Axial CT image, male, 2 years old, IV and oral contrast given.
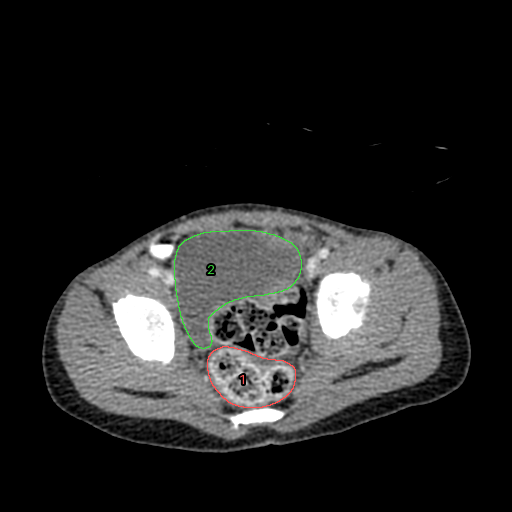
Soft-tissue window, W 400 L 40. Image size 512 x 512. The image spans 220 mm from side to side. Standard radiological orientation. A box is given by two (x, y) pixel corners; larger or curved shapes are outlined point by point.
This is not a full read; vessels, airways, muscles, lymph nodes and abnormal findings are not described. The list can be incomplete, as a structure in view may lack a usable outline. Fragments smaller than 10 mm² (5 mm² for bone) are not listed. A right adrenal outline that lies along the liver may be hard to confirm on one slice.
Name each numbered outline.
1: rectum
2: bladder
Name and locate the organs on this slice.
| Structure | Location |
|---|---|
| Large bowel | outline (166, 232) (178, 234) (180, 235) (180, 237) (178, 237) (175, 241) (170, 256) (165, 260) (159, 261) (150, 256) (148, 249) (155, 238) (160, 234); outline (298, 282) (307, 286) (311, 302) (309, 338) (299, 357) (266, 356) (216, 340) (211, 324) (215, 315) (224, 307) (249, 298) (283, 294) |
| Bladder | outline (229, 230) (262, 231) (291, 242) (299, 252) (301, 269) (298, 278) (287, 289) (235, 299) (216, 310) (208, 318) (211, 344) (201, 348) (189, 337) (180, 316) (174, 259) (178, 246) (184, 240) (203, 232) |
| Rectum | outline (222, 346) (234, 347) (263, 358) (289, 363) (295, 369) (293, 388) (279, 401) (262, 407) (243, 407) (228, 402) (212, 385) (207, 370) (208, 356) (213, 350) |
| Bone | outline (128, 294) (151, 298) (164, 306) (169, 313) (174, 330) (174, 352) (168, 362) (164, 363) (154, 359) (144, 360) (130, 349) (119, 329) (113, 310) (113, 304); outline (264, 408) (277, 410) (282, 412) (283, 414) (281, 417) (273, 421) (238, 423) (236, 427) (234, 426) (234, 423) (231, 419) (233, 416) (251, 410) (258, 410); outline (335, 273) (356, 274) (369, 286) (361, 324) (356, 328) (351, 328) (346, 334) (337, 338) (330, 337) (323, 331) (317, 312) (318, 292) (321, 282) (326, 276) |
| Body surface (skin) | outline (242, 202) (292, 208) (380, 231) (422, 252) (445, 279) (465, 323) (470, 357) (462, 381) (434, 401) (338, 433) (232, 452) (197, 452) (137, 443) (108, 434) (63, 410) (46, 385) (42, 348) (52, 309) (71, 281) (89, 266) (179, 216) (209, 206) |